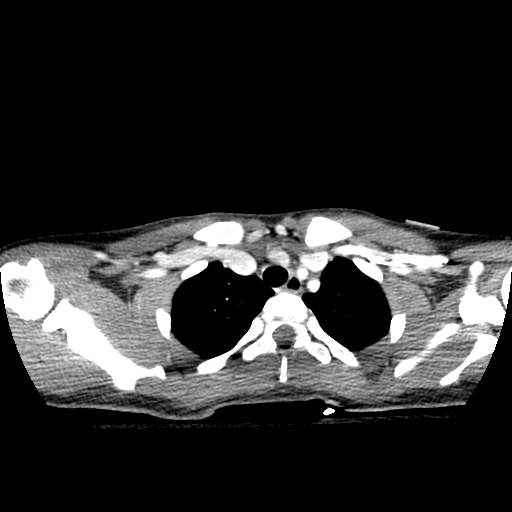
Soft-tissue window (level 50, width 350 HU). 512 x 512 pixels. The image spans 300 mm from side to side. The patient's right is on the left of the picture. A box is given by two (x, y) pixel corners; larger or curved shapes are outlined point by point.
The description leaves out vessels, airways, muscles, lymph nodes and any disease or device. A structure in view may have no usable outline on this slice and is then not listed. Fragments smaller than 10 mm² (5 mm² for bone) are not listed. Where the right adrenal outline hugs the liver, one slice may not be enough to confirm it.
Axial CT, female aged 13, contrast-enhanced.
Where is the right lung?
Outline (214, 262) (238, 276) (254, 276) (262, 282) (269, 268) (284, 270) (286, 277) (282, 283) (268, 286) (271, 294) (235, 343) (221, 353) (207, 356) (176, 335) (172, 328) (172, 312) (174, 298) (182, 285).
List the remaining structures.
Spinal canal: (273, 324)-(296, 347)
Esophagus: (286, 275)-(301, 291)
Left lung: outline (337, 258) (348, 260) (377, 285) (389, 315) (389, 323) (381, 336) (354, 349) (326, 331) (303, 299) (304, 295) (315, 294) (320, 289) (324, 271)
Bones: (1, 258)-(54, 320); outline (64, 298) (72, 306) (88, 313) (92, 317) (94, 325) (121, 355) (146, 369) (160, 366) (165, 376) (163, 378) (156, 375) (139, 377) (135, 380) (133, 388) (126, 390) (115, 385) (112, 377) (91, 360) (80, 356) (75, 358) (74, 356) (79, 354) (67, 347) (67, 334) (63, 328) (59, 327) (50, 332) (42, 329) (43, 321); (156, 308)-(170, 338); (181, 259)-(207, 279); (194, 222)-(242, 244); outline (278, 290) (300, 298) (306, 308) (307, 315) (300, 323) (305, 327) (311, 342) (321, 344) (327, 349) (330, 356) (329, 361) (323, 363) (305, 347) (295, 347) (298, 334) (295, 328) (288, 323) (282, 323) (272, 332) (271, 336) (276, 344) (274, 351) (258, 354) (251, 359) (243, 357) (244, 350) (263, 335) (264, 331) (262, 330) (231, 353) (217, 371) (199, 373) (200, 364) (233, 349) (257, 317) (266, 325) (267, 322) (262, 317) (264, 308) (279, 293); (280, 358)-(286, 381); (305, 217)-(351, 247); outline (311, 317) (314, 317) (318, 325) (328, 336) (353, 355) (357, 362) (356, 365) (348, 365) (333, 355) (329, 347) (311, 332) (307, 326) (307, 322); outline (354, 258) (358, 258) (366, 262) (373, 268) (379, 270) (382, 274) (382, 279) (380, 281) (363, 272) (353, 261); (390, 314)-(405, 342); (394, 357)-(421, 376); outline (451, 323) (457, 324) (459, 326) (456, 331) (449, 335) (444, 341) (429, 349) (429, 341) (445, 325); outline (477, 333) (489, 334) (496, 338) (492, 351) (470, 362) (462, 369) (456, 380) (450, 383) (441, 384) (440, 380) (461, 365) (470, 354) (477, 341) (477, 337) (475, 335); outline (475, 262) (479, 262) (482, 265) (482, 269) (476, 276) (473, 283) (475, 291) (479, 296) (487, 297) (491, 295) (497, 299) (504, 312) (500, 324) (489, 322) (485, 322) (482, 325) (479, 323) (466, 324) (463, 322) (463, 319) (459, 313) (460, 299) (464, 295) (467, 286) (472, 280) (470, 267); (501, 268)-(510, 304)
Skin surface: outline (307, 208) (358, 208) (393, 220) (417, 220) (462, 233) (510, 238) (510, 296) (487, 364) (464, 403) (451, 405) (435, 401) (373, 413) (364, 408) (353, 409) (313, 399) (239, 404) (226, 407) (211, 417) (161, 419) (120, 410) (63, 409) (44, 400) (20, 356) (7, 308) (3, 304) (5, 297) (0, 280) (0, 250) (3, 246) (35, 236) (112, 230) (171, 216) (205, 212) (270, 214)